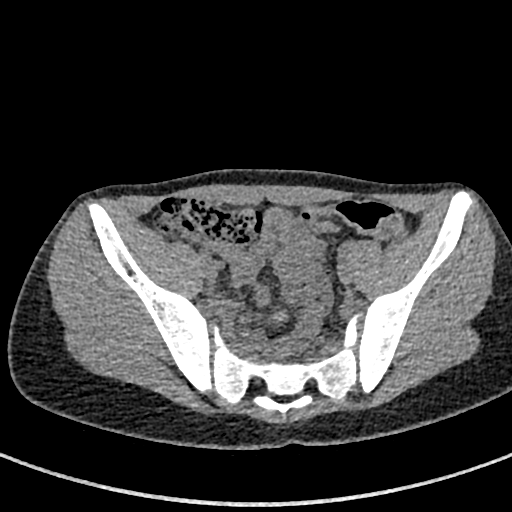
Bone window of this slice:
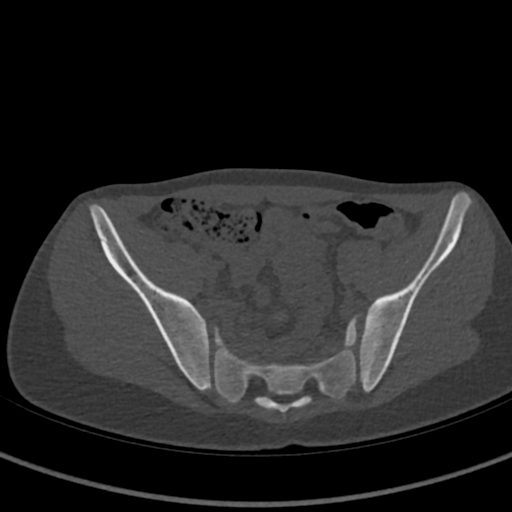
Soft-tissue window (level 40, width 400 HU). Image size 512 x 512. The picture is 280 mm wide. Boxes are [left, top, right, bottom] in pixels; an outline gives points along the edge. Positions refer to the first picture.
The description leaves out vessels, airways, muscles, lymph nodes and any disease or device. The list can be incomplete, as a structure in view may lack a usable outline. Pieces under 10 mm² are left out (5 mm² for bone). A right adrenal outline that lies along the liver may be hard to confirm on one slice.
Axial CT, 13 y, female.
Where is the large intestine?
Outline 169,196 198,198 221,209 257,208 263,212 261,229 245,253 238,259 229,261 209,247 193,243 182,236 164,235 154,226 152,213 159,201; outline 348,199 375,199 392,205 403,218 402,232 397,237 386,240 348,230 321,234 313,231 298,213 300,208 306,205 323,205.
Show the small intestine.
Outline 272,206 288,210 318,239 329,244 326,268 333,288 331,311 312,343 299,355 282,360 258,359 234,351 224,337 220,321 205,293 208,270 214,259 230,265 240,261 258,241 264,228 266,210.
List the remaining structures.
- Bones: outline 92,204 104,209 143,273 157,286 184,297 205,320 209,341 210,388 200,390 186,377 141,298 107,260 90,214 89,207; outline 355,316 356,339 347,348 354,357 355,380 341,397 332,397 322,392 318,380 313,376 308,377 301,389 293,393 279,394 271,391 265,379 259,375 248,377 243,394 235,402 228,401 217,391 214,360 219,346 214,340 215,327 226,349 241,360 249,360 260,366 307,366 331,358 346,348 346,329; outline 259,396 265,396 278,404 289,404 303,396 309,396 311,398 311,401 301,407 290,407 284,412 281,412 278,409 267,409 257,404 254,400; outline 459,192 465,192 471,203 463,217 456,244 423,283 386,370 367,392 360,380 359,351 368,308 376,298 403,288 415,277 438,238 451,199
- Skin surface: outline 233,168 309,170 385,183 454,182 476,192 510,235 510,394 449,419 395,435 340,445 260,450 202,449 136,439 60,417 25,398 16,387 8,366 10,321 30,265 67,207 82,194 105,186 160,182